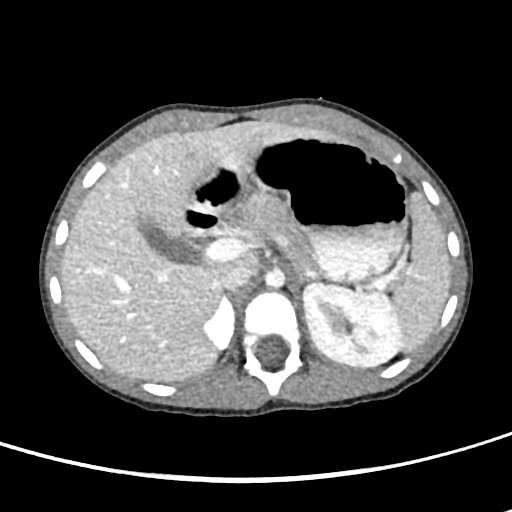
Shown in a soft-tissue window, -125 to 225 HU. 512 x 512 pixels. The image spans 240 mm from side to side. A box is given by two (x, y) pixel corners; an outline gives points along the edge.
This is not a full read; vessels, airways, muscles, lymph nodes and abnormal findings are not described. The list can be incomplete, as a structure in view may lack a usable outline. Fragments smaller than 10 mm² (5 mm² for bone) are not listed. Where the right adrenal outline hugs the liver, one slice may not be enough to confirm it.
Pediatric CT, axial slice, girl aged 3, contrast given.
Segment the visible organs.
| Label | Position |
|---|---|
| Liver | outline (246, 121) (290, 124) (354, 142) (315, 136) (287, 137) (220, 159) (196, 181) (189, 194) (189, 202) (180, 209) (184, 236) (171, 237) (149, 215) (141, 215) (138, 228) (144, 241) (154, 252) (171, 262) (198, 266) (207, 257) (214, 262) (225, 263) (239, 260) (250, 252) (258, 260) (253, 269) (238, 266) (223, 275) (219, 305) (202, 324) (203, 331) (217, 350) (215, 363) (208, 372) (188, 379) (158, 382) (129, 377) (113, 370) (79, 336) (62, 296) (62, 259) (81, 203) (109, 168) (159, 136) (204, 131) |
| Gallbladder | outline (142, 216) (147, 216) (152, 219) (170, 238) (186, 238) (199, 244) (204, 250) (202, 261) (198, 264) (183, 264) (172, 261) (161, 255) (144, 238) (140, 228) (140, 218) |
| Duodenum | (181, 204)-(222, 235) |
| Stomach | outline (298, 138) (347, 145) (356, 143) (403, 178) (408, 190) (406, 240) (396, 260) (380, 275) (358, 283) (325, 279) (310, 239) (291, 219) (286, 201) (277, 195) (257, 190) (249, 192) (242, 218) (237, 220) (230, 220) (221, 212) (192, 201) (198, 181) (220, 161) (274, 142) |
| Small intestine | outline (224, 295) (228, 296) (233, 307) (234, 327) (231, 339) (227, 347) (223, 351) (219, 351) (205, 330) (204, 324) (206, 321) (216, 314) (222, 303) |
| Pancreas | outline (255, 192) (270, 195) (283, 201) (289, 219) (308, 240) (319, 269) (318, 271) (308, 268) (301, 272) (295, 268) (286, 253) (290, 241) (284, 233) (278, 232) (275, 235) (269, 235) (261, 228) (248, 228) (245, 226) (244, 218) (248, 197) (251, 193); (387, 267)-(407, 292) |
| Left adrenal gland | (298, 273)-(309, 281) |
| Left kidney | outline (315, 282) (340, 286) (357, 293) (385, 293) (399, 322) (403, 340) (400, 349) (388, 360) (368, 367) (345, 364) (324, 355) (312, 341) (303, 302) (304, 288) |
| Spleen | outline (414, 192) (424, 194) (443, 231) (449, 256) (450, 282) (433, 331) (416, 351) (403, 353) (404, 335) (391, 297) (403, 286) (412, 263) (413, 223) (409, 197) |
| Bones | (50, 277)-(61, 302); (55, 220)-(68, 244); (76, 340)-(101, 368); (83, 162)-(105, 187); (144, 383)-(174, 395); outline (264, 293) (282, 295) (293, 308) (295, 328) (298, 333) (298, 358) (301, 362) (295, 371) (284, 379) (273, 395) (269, 392) (266, 384) (257, 376) (252, 375) (245, 367) (247, 357) (244, 339) (247, 336) (254, 335) (256, 337) (250, 347) (262, 371) (274, 374) (283, 370) (291, 351) (291, 344) (280, 333) (259, 334) (246, 328) (248, 305); (381, 359)-(409, 377); (423, 182)-(439, 204); (442, 296)-(456, 326); (447, 232)-(459, 255) |
| Skin surface | outline (290, 98) (329, 100) (375, 120) (409, 144) (450, 192) (463, 218) (472, 257) (469, 302) (451, 346) (428, 374) (403, 391) (385, 399) (348, 407) (284, 411) (250, 417) (200, 417) (143, 409) (107, 393) (84, 376) (62, 351) (48, 325) (40, 296) (42, 241) (54, 206) (69, 178) (105, 138) (154, 108) (175, 103) (237, 106) |